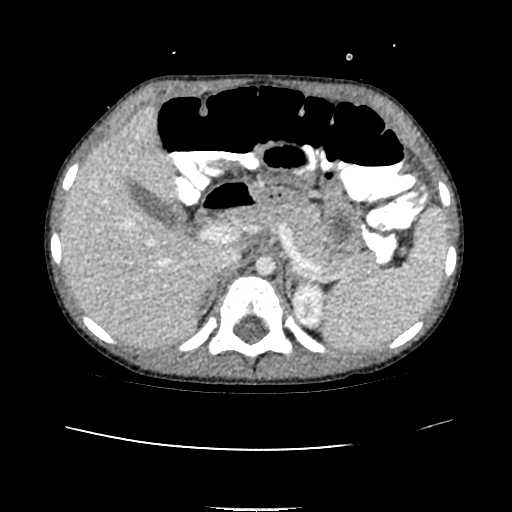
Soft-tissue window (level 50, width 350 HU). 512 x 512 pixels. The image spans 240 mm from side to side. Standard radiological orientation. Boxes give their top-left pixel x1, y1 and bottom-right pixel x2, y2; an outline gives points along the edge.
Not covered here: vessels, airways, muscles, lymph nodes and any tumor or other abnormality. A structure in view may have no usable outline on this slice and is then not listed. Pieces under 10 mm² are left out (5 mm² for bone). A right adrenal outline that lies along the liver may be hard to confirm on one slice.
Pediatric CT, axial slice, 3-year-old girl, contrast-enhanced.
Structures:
- Vertebral canal: x1=235 y1=314 x2=265 y2=342
- Liver: outline [148, 105, 155, 110, 153, 132, 174, 176, 177, 197, 171, 200, 128, 175, 119, 180, 121, 191, 140, 213, 160, 228, 182, 232, 203, 242, 225, 245, 215, 255, 213, 274, 195, 308, 196, 329, 177, 342, 160, 346, 125, 343, 105, 330, 82, 307, 66, 274, 61, 243, 64, 208, 84, 162, 99, 144]; area 49.2 cm²
- Gallbladder: outline [124, 177, 132, 178, 171, 203, 178, 210, 180, 215, 181, 224, 179, 228, 176, 230, 167, 229, 142, 213, 130, 201, 123, 191, 121, 180]; area 3.5 cm²
- Spleen: outline [433, 206, 439, 206, 445, 217, 446, 253, 439, 284, 425, 311, 401, 333, 379, 345, 341, 349, 329, 344, 322, 336, 321, 325, 330, 291, 351, 278, 404, 266, 414, 226]; area 20.2 cm²
- Stomach: x1=257 y1=188 x2=310 y2=204; area 1.6 cm²
- Pancreas: outline [264, 205, 315, 207, 321, 216, 322, 246, 327, 255, 333, 259, 343, 259, 354, 254, 368, 252, 373, 255, 376, 268, 352, 277, 341, 278, 335, 273, 325, 272, 319, 265, 302, 257, 294, 247, 290, 230, 285, 224, 252, 226, 228, 217, 228, 214, 233, 211]; area 8.3 cm²
- Duodenum: outline [233, 179, 242, 179, 248, 182, 253, 189, 258, 203, 256, 205, 228, 211, 206, 223, 196, 223, 194, 221, 196, 212, 207, 192, 216, 184]; area 3.8 cm²
- Small bowel: x1=209 y1=160 x2=239 y2=171; x1=260 y1=144 x2=316 y2=189; x1=319 y1=173 x2=361 y2=257; area 9.7 cm²
- Large bowel: outline [252, 84, 287, 86, 329, 99, 362, 102, 379, 112, 395, 130, 405, 149, 407, 162, 424, 181, 429, 195, 425, 207, 412, 224, 395, 231, 397, 246, 389, 261, 378, 263, 361, 235, 361, 225, 367, 212, 378, 204, 351, 199, 334, 171, 294, 173, 308, 163, 308, 157, 299, 145, 293, 143, 277, 143, 263, 148, 258, 154, 261, 168, 256, 171, 227, 159, 209, 159, 208, 165, 223, 172, 208, 183, 196, 203, 186, 205, 182, 202, 176, 176, 156, 135, 160, 105, 173, 96, 203, 95, 231, 86]; area 49.9 cm²
- Right adrenal: x1=197 y1=280 x2=217 y2=315
- Left adrenal: x1=285 y1=265 x2=296 y2=300
- Left kidney: x1=293 y1=282 x2=324 y2=328; area 2.6 cm²
- Bone: x1=51 y1=234 x2=61 y2=262; x1=63 y1=165 x2=77 y2=189; x1=84 y1=318 x2=112 y2=342; x1=180 y1=318 x2=216 y2=350; outline [248, 277, 260, 278, 273, 289, 282, 312, 281, 329, 291, 345, 288, 352, 269, 349, 255, 355, 247, 355, 234, 349, 217, 353, 210, 351, 210, 343, 220, 328, 220, 309, 231, 285, 239, 278] with a hole [250, 312, 255, 312, 262, 317, 270, 328, 266, 336, 251, 345, 244, 343, 232, 331, 234, 323, 245, 313]; outline [289, 317, 293, 319, 294, 323, 306, 335, 320, 344, 323, 347, 323, 350, 312, 351, 303, 345, 298, 340, 292, 330, 286, 325, 286, 320]; x1=391 y1=322 x2=421 y2=347; x1=439 y1=183 x2=449 y2=205; x1=445 y1=248 x2=455 y2=274
- Body surface (skin): outline [168, 75, 352, 80, 389, 95, 414, 118, 449, 171, 463, 221, 462, 264, 453, 298, 438, 325, 420, 345, 381, 370, 328, 383, 201, 385, 154, 379, 132, 372, 103, 355, 73, 328, 58, 304, 46, 266, 44, 227, 54, 181, 76, 143, 115, 102, 139, 84]